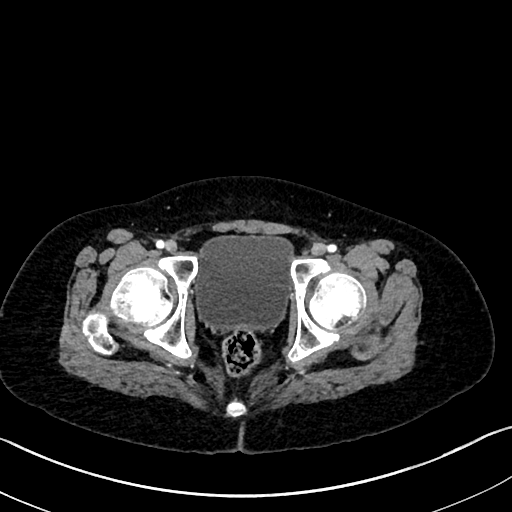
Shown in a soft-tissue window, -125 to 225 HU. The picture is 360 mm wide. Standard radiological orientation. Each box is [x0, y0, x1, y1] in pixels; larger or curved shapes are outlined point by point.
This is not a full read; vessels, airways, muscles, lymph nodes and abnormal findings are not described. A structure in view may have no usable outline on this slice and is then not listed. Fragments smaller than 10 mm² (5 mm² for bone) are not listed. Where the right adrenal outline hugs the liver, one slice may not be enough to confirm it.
Axial CT image, 13 y, boy, with contrast.
Structures:
Head of the right femur: outline 92,314 102,314 106,317 106,329 118,345 118,348 114,353 106,355 97,352 92,347 84,333 82,327 83,322 88,316; outline 135,268 150,268 163,274 172,299 172,306 168,314 151,325 142,325 124,319 116,314 109,304 112,294 125,274
Bladder: outline 232,235 275,236 291,243 293,252 285,310 281,321 271,329 222,331 205,323 198,313 196,283 201,249 212,238
Rectum: outline 242,329 252,331 257,338 260,346 259,363 252,373 239,378 231,378 227,375 225,370 221,346 223,341 233,332
Head of the left femur: outline 334,273 342,273 354,278 361,285 365,294 365,307 361,315 352,324 340,329 332,329 320,324 312,315 309,305 319,282 326,276
Remaining bones: outline 172,256 193,256 197,260 197,272 186,288 187,297 185,302 183,334 191,352 187,357 174,355 160,345 150,341 144,335 147,329 155,329 164,324 174,314 178,306 177,284 173,277 158,265 161,259; outline 232,402 239,402 242,404 245,408 245,411 238,415 229,414 227,408 228,405; outline 298,259 320,259 325,261 329,266 326,272 320,272 309,279 305,286 303,305 307,316 313,323 322,330 337,334 339,337 329,345 317,349 301,359 293,361 288,355 296,340 298,310 296,304 296,288 291,276 291,265 294,260
Body surface (skin): outline 222,176 265,176 301,184 401,220 443,243 468,269 489,311 494,350 485,375 471,388 439,407 377,435 316,449 214,455 172,453 94,435 24,403 1,384 1,299 25,259 48,232 63,221 90,210 137,202 188,182